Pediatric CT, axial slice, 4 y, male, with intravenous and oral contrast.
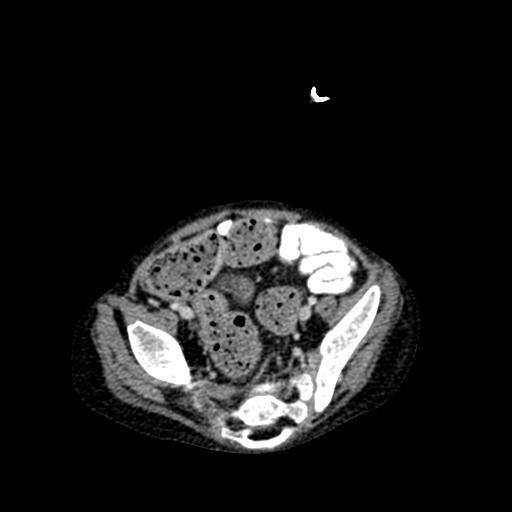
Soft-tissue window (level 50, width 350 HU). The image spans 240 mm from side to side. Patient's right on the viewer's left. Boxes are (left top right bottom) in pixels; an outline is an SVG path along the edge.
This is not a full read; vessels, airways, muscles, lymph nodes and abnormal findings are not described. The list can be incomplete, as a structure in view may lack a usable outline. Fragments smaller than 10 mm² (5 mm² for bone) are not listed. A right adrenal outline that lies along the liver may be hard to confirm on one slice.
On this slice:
[{"structure": "large intestine", "location": ["outline M247 217H257L277 229L274 234L277 251L271 258L254 265L234 268L224 263L221 267L224 273L235 276L236 284L232 291L224 292L228 308L239 309L251 319L262 345L253 373L245 382L238 383L225 376L210 357L191 302L171 301L149 294L142 289L140 281L154 257L170 246L210 228L224 237L239 220Z", "(254 285 306 335)"], "area": "about 28.2 cm² on this slice"},
{"structure": "small intestine", "location": ["(215 219 233 235)", "(263 218 277 223)", "outline M286 223L314 224L332 232L345 242L359 266L353 273L355 285L351 291L337 295L311 293L306 284L309 275H301L297 268L300 259L297 258L290 264L280 262L278 250L281 230Z"], "area": "about 9.6 cm² on this slice"},
{"structure": "urinary bladder", "location": ["(233 275 255 302)"], "area": "about 1.0 cm² on this slice"},
{"structure": "skeleton", "location": ["outline M137 321L165 332L176 341L188 368L190 387L184 383L175 384L154 377L141 365L132 349L128 332V326Z", "outline M226 428L235 432L240 430H248L249 432L246 437L254 442L267 441L275 438L279 436L285 429H288L291 432L284 440L271 447H247L235 439L231 440L223 437V433Z", "(234 395 307 425)", "(298 374 312 400)", "outline M372 286H377L379 290L375 315L341 369L331 398L318 411L315 408L314 394L317 389L316 377L323 358L320 351L322 342L326 335Z"]},
{"structure": "outer skin contour", "location": ["outline M255 198L278 200L333 217L385 259L407 283L417 304L419 337L412 363L396 391L376 408L314 439L288 449L258 454L221 452L151 437L90 408L75 388L70 360L74 331L84 312L113 283L136 252L178 220L209 206Z"]}]